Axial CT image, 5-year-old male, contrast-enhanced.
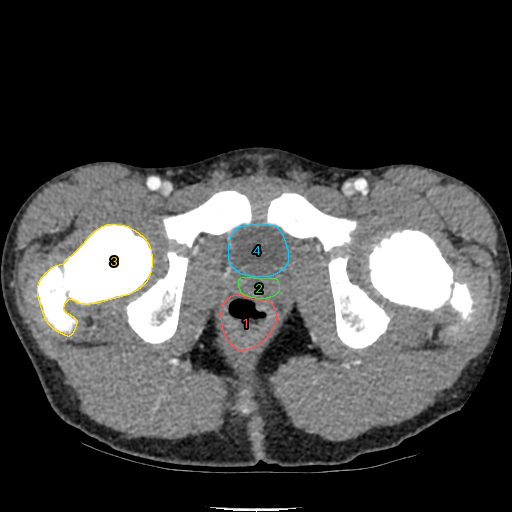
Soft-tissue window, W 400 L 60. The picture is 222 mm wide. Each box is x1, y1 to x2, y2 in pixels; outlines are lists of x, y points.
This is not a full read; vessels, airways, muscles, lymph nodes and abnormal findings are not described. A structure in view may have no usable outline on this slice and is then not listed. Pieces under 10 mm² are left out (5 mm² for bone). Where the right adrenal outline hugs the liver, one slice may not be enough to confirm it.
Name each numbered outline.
1: rectum
2: prostate gland
3: upper right femur
4: bladder
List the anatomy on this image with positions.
Upper right femur at outline [106, 224, 128, 226, 146, 239, 152, 254, 150, 275, 140, 288, 126, 295, 89, 304, 69, 299, 63, 308, 77, 323, 71, 335, 64, 335, 53, 329, 44, 318, 37, 296, 38, 282, 45, 272, 62, 264, 95, 230]; area 13.5 cm². Rectum: x1=220 y1=294 x2=276 y2=351; area 4.6 cm². The bladder is at outline [249, 224, 273, 225, 281, 231, 288, 249, 288, 262, 282, 270, 270, 276, 250, 276, 239, 273, 230, 265, 228, 260, 230, 236, 236, 228]; area 5.2 cm². Prostate gland: x1=238 y1=277 x2=279 y2=298; area 1.5 cm². Upper left femur: outline [400, 227, 424, 232, 453, 269, 453, 276, 469, 285, 474, 303, 470, 321, 464, 322, 460, 313, 449, 303, 437, 311, 423, 310, 391, 301, 372, 285, 365, 270, 366, 252, 381, 234]; area 12.1 cm². Remaining bones: outline [168, 252, 175, 252, 178, 256, 188, 260, 178, 322, 171, 337, 159, 343, 151, 343, 145, 341, 132, 328, 128, 322, 126, 308, 130, 302, 146, 292, 159, 279, 165, 277, 169, 268]; outline [221, 191, 236, 191, 247, 198, 251, 211, 251, 219, 248, 223, 240, 223, 229, 231, 220, 234, 201, 231, 194, 238, 190, 247, 167, 236, 164, 225, 166, 218, 189, 212]; outline [284, 193, 295, 193, 302, 196, 326, 215, 354, 221, 356, 225, 349, 233, 350, 240, 342, 245, 333, 246, 326, 251, 316, 236, 299, 238, 291, 235, 279, 225, 269, 223, 267, 214, 270, 203]; outline [338, 257, 347, 258, 346, 273, 349, 281, 362, 290, 389, 318, 385, 331, 372, 343, 362, 348, 350, 347, 337, 334, 328, 264]. Body surface (skin) at outline [251, 147, 284, 150, 346, 168, 402, 164, 422, 166, 464, 182, 489, 204, 510, 238, 511, 272, 507, 299, 510, 304, 481, 375, 466, 399, 453, 412, 392, 448, 342, 464, 309, 467, 198, 467, 151, 461, 96, 441, 56, 412, 1, 303, 1, 239, 21, 206, 50, 179, 85, 164, 118, 162, 148, 167, 175, 166].